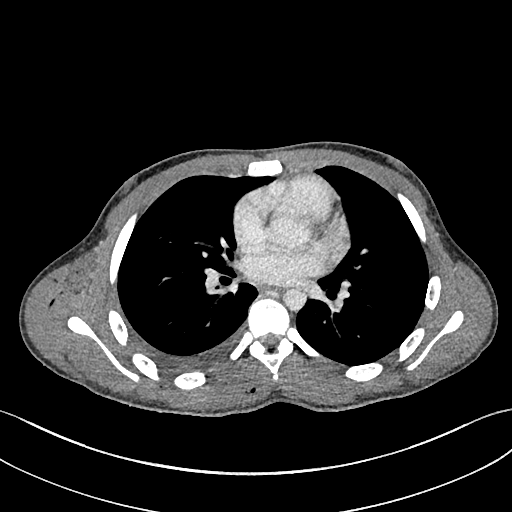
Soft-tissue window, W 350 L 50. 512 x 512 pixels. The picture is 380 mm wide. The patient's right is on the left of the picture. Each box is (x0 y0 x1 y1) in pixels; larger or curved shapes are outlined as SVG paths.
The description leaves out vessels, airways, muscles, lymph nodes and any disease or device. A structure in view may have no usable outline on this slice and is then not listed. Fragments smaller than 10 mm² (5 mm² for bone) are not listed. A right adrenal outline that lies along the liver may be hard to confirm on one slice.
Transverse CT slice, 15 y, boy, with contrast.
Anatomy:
Right lung at outline M193 176H248L266 178L267 182L249 189L233 204L234 246L231 247L222 235L219 237V255L232 273L229 275L213 267L203 269V293L216 297L209 306L211 309L228 293L235 296L242 284L256 290L257 294L247 306L245 318L232 333L213 346L180 355L155 347L132 326L120 302L118 273L138 221L167 190Z with a hole M197 239L216 248L212 250L195 244Z with a hole M202 249L210 250L206 258L201 256Z with a hole M165 275L174 277L161 283L160 281Z; (221 277 229 283). The heart is at outline M294 175H314L331 187L345 220L347 250L339 263L320 277L302 280L258 277L242 264L235 235V208L254 190Z. Esophagus: (260 284 285 295). The spinal canal is at (263 333 277 346). Left lung at outline M327 166H340L356 172L392 196L411 223L427 265L423 308L411 331L381 357L357 365L337 361L321 353L300 334L296 325L298 313L311 300L324 303L332 319L335 312L341 311L353 286L344 276L331 299L326 294L327 289L319 283L336 269L352 247V234L342 197L318 172Z with a hole M363 247L370 251L360 256L358 252Z. Skeleton at outline M73 316H76L81 319L91 329L119 364L128 371L136 374L138 379L135 381L119 370L113 364L100 345L93 338L88 335L80 334L73 331L68 326V320Z; outline M134 215L135 219L133 227L121 256L115 278L112 282L110 280L109 272L113 248L122 228L128 220Z; (109 311 127 345); outline M135 354L144 355L155 364L158 378L157 379H152L137 368L133 362V357Z; (175 372 205 389); outline M264 299H270L277 302L287 312L289 321L285 332L283 334H276L270 331L257 337L253 336L251 341L240 354L235 359H233L231 354L240 343L244 334L246 332H251L248 323V316L252 305L257 301Z; (248 160 281 175); outline M290 328H294L300 337L317 353V355L307 354L295 342L292 341V349L281 361L276 372L277 378L274 379V374L270 369L250 352V346L255 341H258L263 346V352L265 354H277L279 352L278 346L284 338L286 339L288 337L287 332Z; (346 363 381 381); outline M399 194L406 198L418 213L424 227L425 240H423L416 231L398 197Z; outline M419 328L423 329L424 332L421 341L405 359L400 360V346L409 335Z; outline M457 311H460L463 315V319L458 327L453 331L444 333L440 336L431 346L423 359L415 367L412 369H408V366L421 355L428 344L443 329L452 315Z; (426 276 440 309). Outer skin contour at outline M308 142H341L377 150L402 162L424 185L448 233L485 275L495 296V332L488 345L468 365L410 395L352 409L318 411L279 402L242 413L210 417L152 411L109 399L57 374L32 354L20 330V307L28 287L43 269L89 232L108 201L129 178L166 158L194 150H259Z.